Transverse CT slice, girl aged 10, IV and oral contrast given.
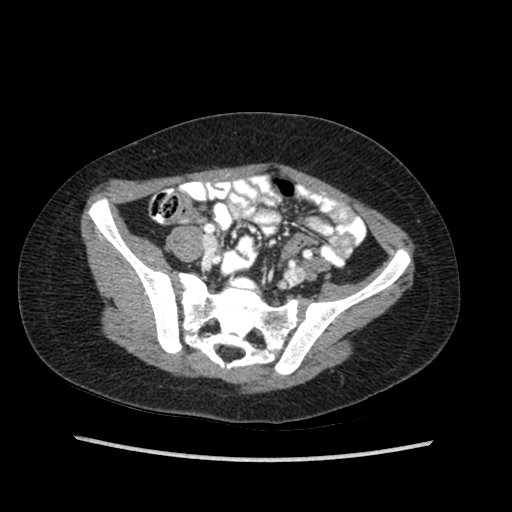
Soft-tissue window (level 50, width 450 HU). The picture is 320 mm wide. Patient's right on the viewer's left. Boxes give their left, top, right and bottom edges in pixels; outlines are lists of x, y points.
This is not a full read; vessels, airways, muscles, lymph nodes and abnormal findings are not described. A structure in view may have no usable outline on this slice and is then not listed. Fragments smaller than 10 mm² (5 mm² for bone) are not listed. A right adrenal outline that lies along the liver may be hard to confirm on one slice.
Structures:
| Label | Position |
|---|---|
| Small bowel | outline (259, 174) (268, 176) (272, 187) (282, 199) (276, 206) (281, 214) (279, 229) (268, 237) (264, 237) (259, 227) (245, 218) (234, 219) (226, 232) (220, 230) (211, 217) (212, 207) (220, 200) (218, 198) (195, 200) (179, 185) (190, 182) (221, 182); left=221, top=234, right=259, bottom=277; outline (298, 184) (347, 204) (364, 223) (365, 237) (354, 246) (343, 267) (334, 267) (321, 257) (320, 247) (329, 243) (324, 235) (296, 221) (298, 218) (309, 215) (325, 216) (310, 201) (298, 199); area 30.3 cm² |
| Large bowel | left=148, top=187, right=207, bottom=224; left=273, top=177, right=295, bottom=198; outline (296, 231) (305, 233) (315, 238) (319, 241) (319, 243) (317, 245) (306, 246) (300, 252) (290, 257) (278, 269) (277, 266) (281, 252) (289, 238); area 10.8 cm² |
| Bone | outline (102, 199) (107, 201) (116, 229) (129, 250) (144, 265) (154, 271) (166, 274) (170, 279) (175, 296) (178, 340) (181, 346) (175, 353) (166, 351) (158, 340) (154, 313) (136, 271) (98, 229) (88, 213) (92, 205); outline (180, 273) (194, 275) (214, 295) (232, 287) (230, 279) (246, 278) (255, 286) (252, 291) (270, 307) (277, 308) (296, 300) (295, 326) (282, 335) (281, 347) (267, 351) (274, 358) (264, 363) (228, 368) (228, 364) (242, 359) (246, 352) (240, 346) (218, 342) (213, 345) (213, 350) (223, 362) (222, 367) (198, 347) (187, 343) (187, 335) (195, 334) (201, 340) (220, 334) (222, 328) (216, 317) (205, 320) (195, 331) (184, 328) (182, 299) (185, 288) with a hole (252, 328) (264, 336) (264, 348) (257, 349) (245, 340) (245, 335); outline (400, 249) (407, 253) (409, 262) (390, 285) (340, 312) (317, 337) (293, 371) (288, 374) (281, 374) (275, 369) (298, 327) (305, 319) (305, 312) (311, 303) (343, 299) (362, 290) (385, 269) |
| Body surface (skin) | outline (231, 112) (301, 114) (347, 126) (389, 151) (425, 190) (451, 238) (459, 276) (460, 302) (457, 320) (448, 340) (417, 373) (358, 403) (304, 421) (279, 425) (226, 424) (149, 413) (97, 397) (64, 381) (36, 353) (20, 316) (18, 266) (26, 236) (55, 192) (81, 168) (122, 146) (181, 122) |